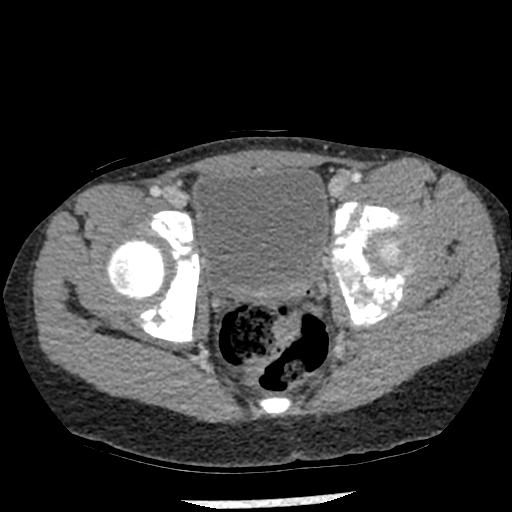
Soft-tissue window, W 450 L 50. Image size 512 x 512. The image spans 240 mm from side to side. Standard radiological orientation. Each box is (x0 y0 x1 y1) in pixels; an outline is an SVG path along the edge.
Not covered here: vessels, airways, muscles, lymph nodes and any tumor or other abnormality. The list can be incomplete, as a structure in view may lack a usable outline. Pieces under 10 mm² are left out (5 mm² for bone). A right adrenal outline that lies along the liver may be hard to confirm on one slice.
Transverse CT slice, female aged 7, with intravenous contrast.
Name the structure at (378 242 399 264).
Left femoral head.
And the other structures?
- Urinary bladder: outline M284 168L312 170L323 182L328 237L317 275L309 285L274 287L228 296L214 294L208 288L205 275L193 200L195 181L209 174Z
- Rectum: outline M266 297H300L318 302L325 312L331 333L330 355L319 376L301 389L275 397L257 395L240 385L220 366L213 349L216 321L223 309L245 300Z
- Uterus and cervix: (262 287 314 297)
- Right femoral head: outline M130 242H146L155 247L161 257L162 281L156 290L144 297L134 298L121 294L114 287L108 274V264L113 253L120 246Z
- Other bones: outline M163 211L180 212L188 216L192 238L188 244L189 251L183 258L188 259L196 255L199 261L191 337L187 341H171L155 337L143 327L142 314L158 306L165 298L177 270V260L171 245L151 225L154 216Z; (262 398 288 413); outline M348 202L355 203V207L343 234L358 225L367 206L385 208L398 217L394 226L372 231L362 250L369 265V273L373 277L392 278L400 275L403 279L401 297L397 303L393 305L391 299L385 300L381 305L385 312L384 317L369 324H356L352 320L333 262L332 245L338 236L334 229L336 212Z
- Outer skin contour: outline M239 136H298L412 152L475 180L489 190L510 214V302L475 385L452 418L433 435L384 451L330 460L263 467H199L150 459L87 439L60 419L39 390L22 358L2 300L4 282L31 232L74 192L105 172L183 148Z